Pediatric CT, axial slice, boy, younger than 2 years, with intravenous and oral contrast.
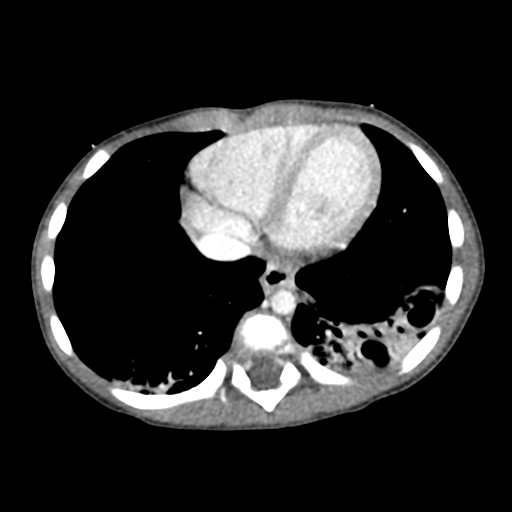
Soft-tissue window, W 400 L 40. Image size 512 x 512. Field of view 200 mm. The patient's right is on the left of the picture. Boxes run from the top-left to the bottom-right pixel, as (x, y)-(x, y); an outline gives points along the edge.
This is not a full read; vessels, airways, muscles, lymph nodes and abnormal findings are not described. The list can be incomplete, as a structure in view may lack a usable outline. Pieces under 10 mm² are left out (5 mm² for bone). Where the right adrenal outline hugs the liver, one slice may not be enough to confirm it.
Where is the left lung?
Outline (366, 124) (383, 130) (403, 144) (437, 186) (447, 217) (451, 247) (449, 272) (442, 287) (427, 283) (418, 287) (429, 293) (434, 301) (433, 314) (424, 325) (410, 322) (408, 313) (413, 304) (406, 296) (402, 305) (380, 321) (335, 322) (323, 318) (326, 326) (321, 340) (303, 345) (294, 337) (292, 320) (296, 308) (313, 298) (297, 285) (297, 273) (343, 251) (376, 207) (380, 195) (382, 165) (376, 148) (362, 129).
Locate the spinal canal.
At (248, 351)-(280, 386).
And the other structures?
Right lung: outline (167, 132) (221, 133) (220, 137) (190, 157) (177, 187) (179, 211) (175, 222) (192, 246) (204, 258) (214, 262) (237, 262) (250, 257) (264, 264) (257, 277) (262, 299) (239, 317) (228, 347) (215, 360) (208, 374) (195, 385) (181, 390) (176, 389) (176, 385) (186, 378) (175, 377) (170, 369) (156, 383) (147, 377) (142, 382) (136, 381) (133, 375) (125, 378) (101, 375) (74, 349) (54, 302) (56, 241) (76, 193) (123, 146)
Heart: outline (303, 124) (359, 128) (367, 137) (380, 166) (375, 202) (344, 248) (330, 249) (326, 255) (316, 257) (266, 257) (255, 253) (252, 244) (241, 237) (196, 230) (181, 214) (181, 189) (185, 187) (191, 192) (196, 191) (186, 169) (198, 152) (230, 136)
Esophagus: (263, 264)-(289, 289)
Skeleton: (41, 256)-(54, 290); (48, 203)-(65, 238); (51, 316)-(71, 354); (83, 151)-(108, 177); outline (219, 360) (221, 360) (225, 366) (225, 373) (221, 383) (209, 397) (185, 401) (166, 408) (142, 409) (127, 404) (115, 396) (112, 392) (114, 389) (120, 389) (144, 395) (179, 394) (200, 384) (212, 372); outline (287, 363) (293, 365) (299, 373) (299, 377) (296, 383) (284, 394) (270, 411) (265, 409) (232, 383) (233, 368) (234, 365) (237, 364) (243, 368) (249, 380) (249, 386) (253, 391) (277, 389) (282, 384) (280, 376) (284, 366); (241, 314)-(287, 349); outline (304, 352) (307, 352) (321, 366) (343, 376) (348, 381) (343, 384) (322, 383) (318, 381) (312, 376) (301, 362) (302, 354); outline (436, 327) (439, 328) (439, 335) (433, 347) (414, 367) (405, 372) (402, 371) (402, 362) (409, 351) (433, 328); outline (411, 144) (421, 149) (435, 164) (441, 175) (441, 181) (436, 181) (423, 167) (414, 153); (446, 266)-(462, 303); (449, 210)-(463, 246)
Outer skin contour: outline (288, 99) (341, 101) (372, 108) (422, 141) (447, 167) (474, 216) (484, 258) (481, 288) (459, 336) (437, 365) (409, 387) (355, 411) (297, 426) (229, 431) (170, 428) (147, 423) (102, 404) (60, 365) (42, 329) (34, 293) (32, 260) (36, 237) (51, 202) (78, 165) (95, 149) (112, 140) (193, 109) (244, 107)